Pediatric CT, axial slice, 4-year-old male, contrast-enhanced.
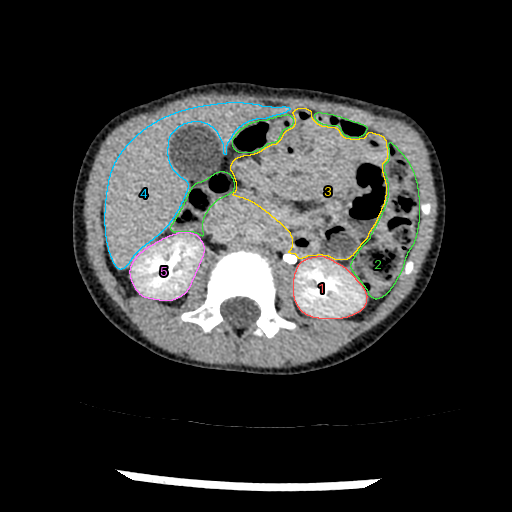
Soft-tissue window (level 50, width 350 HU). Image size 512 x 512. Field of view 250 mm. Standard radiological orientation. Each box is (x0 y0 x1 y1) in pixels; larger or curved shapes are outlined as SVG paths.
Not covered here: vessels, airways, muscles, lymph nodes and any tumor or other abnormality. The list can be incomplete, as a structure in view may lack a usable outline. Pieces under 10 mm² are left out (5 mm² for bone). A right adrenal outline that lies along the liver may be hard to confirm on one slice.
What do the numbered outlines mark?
1: left kidney
2: large bowel
3: small bowel
4: liver
5: right kidney
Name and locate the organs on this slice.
| Label | Position |
|---|---|
| Liver | outline M226 102L290 109L244 123L227 143L226 154L217 132L208 124L192 121L179 126L169 137L167 154L172 168L188 183L183 201L169 224L124 268H117L108 251L104 225L108 179L117 157L138 133L157 120L188 108Z |
| Gallbladder | (169 123 221 180) |
| Duodenum | outline M226 198L244 200L262 210L287 232L290 239V246L284 251H279L270 246L266 242L268 228L264 222L257 220L222 222L217 224L211 232H207L204 229L206 217L215 204Z |
| Small bowel | outline M297 108L310 110L318 124L335 127L346 138H363L372 132L386 140L387 158L382 164L386 183L384 204L367 238L347 259L321 254L298 258L288 252L292 238L278 221L253 202L232 194L236 189L230 170L232 161L275 144L294 125L292 112Z |
| Large bowel | outline M219 171H224L231 175L234 181V188L232 192L218 199L205 214L202 222L203 235L192 231H172L170 226L182 207L191 187L195 183L200 182Z; outline M286 114L293 118V123L291 126L282 131L277 141L268 143L262 148L253 152H238L233 148V137L241 128L247 124L258 120H266Z; outline M317 112L333 114L358 122L365 125L367 129L365 133L359 137L346 136L342 133L337 125H326L318 122L314 117V114Z; outline M389 142L404 155L414 172L419 196V222L414 243L395 283L385 295L375 299L368 294L350 264L370 237L387 200L388 183L384 164L389 158Z |
| Right kidney | outline M178 232L196 234L204 246L203 256L189 288L184 294L172 300L142 296L135 289L130 278L129 270L133 260L148 246Z |
| Left kidney | outline M316 256H324L342 265L362 285L367 297L360 311L342 318H318L307 315L299 309L293 296L294 273L301 261Z |
| Bone | outline M241 251L257 254L265 260L270 268L275 290L273 301L275 312L282 319L294 324L293 328L280 327L271 337L263 332L260 335L255 333L259 328L256 322L261 309L255 300L241 295L229 297L220 304L222 320L209 331H205L197 323L184 321L181 318L184 313L192 312L204 304L212 271L219 261L224 256Z; (405 262 413 273); (422 204 429 213) |
| Body surface (skin) | outline M217 82L317 90L388 106L412 118L426 133L435 150L443 179L445 216L439 253L429 281L412 307L386 333L345 361L294 374L218 370L173 361L140 345L113 325L84 284L74 254L72 213L78 174L92 141L112 118L125 110L178 90Z |